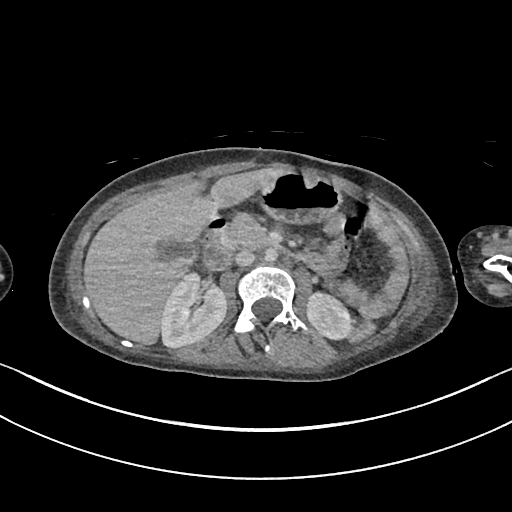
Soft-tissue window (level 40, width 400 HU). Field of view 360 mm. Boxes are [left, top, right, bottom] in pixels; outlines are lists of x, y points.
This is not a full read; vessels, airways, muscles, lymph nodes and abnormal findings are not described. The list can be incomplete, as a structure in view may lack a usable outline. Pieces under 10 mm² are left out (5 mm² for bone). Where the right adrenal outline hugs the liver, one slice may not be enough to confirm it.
CT, axial slice, girl, 16 years old, with contrast.
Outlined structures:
| Label | Position |
|---|---|
| Liver | outline 265,169 282,171 245,199 219,209 196,238 162,234 154,239 152,250 157,261 189,269 164,300 158,336 153,343 124,337 101,320 86,290 84,264 92,240 103,225 128,208 168,190 201,181 201,194 206,196 213,184 223,177 |
| Gallbladder | [154, 237, 197, 263] |
| Stomach | outline 297,172 327,180 339,189 341,201 335,211 326,219 310,224 287,223 272,217 265,210 261,197 262,189 281,174 |
| Pancreas | [219, 213, 278, 251] |
| Duodenum | [202, 218, 233, 271]; [295, 252, 324, 271] |
| Small intestine | outline 351,201 366,204 379,213 395,231 407,254 408,279 403,295 393,311 376,320 357,315 323,287 325,257 320,249 344,232 346,209 with a hole 368,226 389,246 394,260 388,283 374,294 343,274 353,240 |
| Large intestine | [322, 212, 345, 236]; [348, 317, 376, 344] |
| Right kidney | outline 190,273 199,276 199,286 196,299 189,310 193,312 198,309 204,302 207,289 216,286 225,298 226,312 221,322 201,339 180,347 169,347 164,344 161,335 164,307 176,285 |
| Left kidney | [306, 292, 350, 339] |
| Bones | [83, 297, 89, 307]; [122, 340, 130, 345]; outline 259,267 274,267 283,270 291,278 294,285 291,302 292,311 305,328 300,325 294,328 290,320 286,323 274,321 274,318 282,311 283,304 278,298 266,294 254,301 250,307 254,316 249,320 253,327 244,332 236,331 236,324 244,306 244,301 240,295 240,283 246,275; outline 499,254 510,257 510,265 506,267 510,274 510,281 501,272 489,270 483,265 483,263 486,260 |
| Skin surface | outline 223,147 271,148 306,154 369,170 401,188 422,208 445,243 457,294 457,304 447,325 432,339 399,357 348,377 314,383 227,379 158,371 114,359 75,339 59,324 52,311 48,282 60,239 78,211 104,186 139,166 185,152; outline 491,224 511,227 511,306 508,307 483,303 469,293 462,280 463,271 457,255 461,240 472,230 |